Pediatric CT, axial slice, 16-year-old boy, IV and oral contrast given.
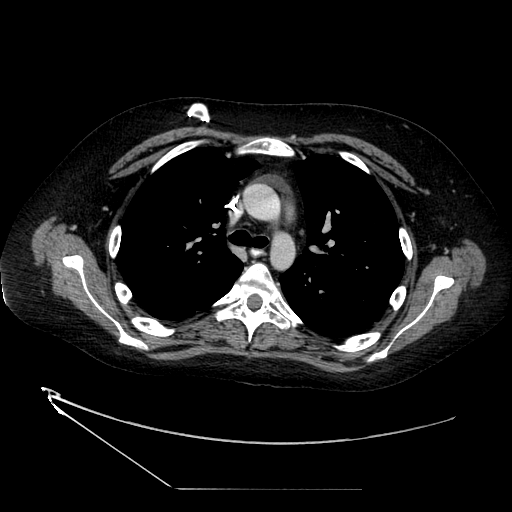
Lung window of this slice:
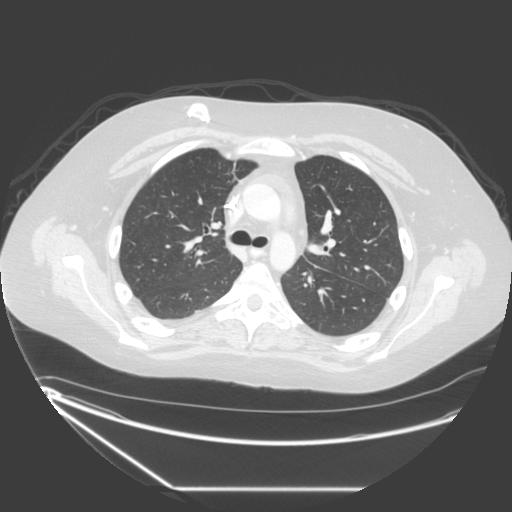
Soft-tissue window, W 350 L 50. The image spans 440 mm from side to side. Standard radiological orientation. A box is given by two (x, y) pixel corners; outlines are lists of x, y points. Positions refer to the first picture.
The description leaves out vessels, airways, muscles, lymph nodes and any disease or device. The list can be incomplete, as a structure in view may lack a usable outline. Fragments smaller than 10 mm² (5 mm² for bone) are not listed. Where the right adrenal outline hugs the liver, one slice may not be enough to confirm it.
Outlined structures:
- Spinal canal: (247, 294)-(261, 310)
- Right lung: outline (196, 148) (214, 148) (229, 160) (245, 158) (257, 164) (237, 181) (223, 204) (225, 246) (243, 267) (229, 290) (209, 306) (180, 319) (161, 319) (151, 314) (134, 296) (120, 270) (118, 253) (122, 241) (122, 220) (136, 193) (157, 170) with a hole (213, 221) (220, 221) (222, 225) (215, 230) (211, 227) with a hole (198, 235) (202, 240) (185, 252) (183, 244)
- Left lung: outline (317, 154) (338, 158) (376, 182) (395, 214) (403, 255) (401, 278) (379, 314) (365, 328) (348, 335) (325, 335) (309, 327) (290, 306) (280, 282) (280, 277) (306, 250) (328, 256) (326, 250) (336, 243) (331, 237) (320, 245) (308, 241) (304, 199) (294, 165) with a hole (328, 210) (332, 212) (332, 228) (323, 234) (320, 230) with a hole (320, 288) (326, 292) (321, 299) (317, 292)
- Esophagus: (249, 248)-(264, 257)
- Bones: outline (69, 255) (81, 256) (84, 262) (82, 269) (84, 279) (86, 282) (86, 287) (98, 305) (115, 320) (129, 336) (143, 342) (147, 346) (146, 349) (143, 347) (123, 343) (119, 340) (120, 335) (118, 328) (107, 316) (94, 305) (84, 289) (78, 272) (75, 269) (66, 267) (64, 265) (62, 258) (64, 256); (108, 226)-(121, 257); (115, 283)-(131, 304); outline (137, 316) (154, 319) (164, 328) (171, 329) (173, 330) (173, 332) (166, 336) (153, 336) (147, 334) (138, 329) (132, 322) (132, 320); outline (186, 142) (199, 143) (190, 149) (173, 156) (153, 171) (152, 170) (152, 168) (157, 162) (169, 151) (180, 144); outline (257, 264) (266, 266) (274, 287) (300, 322) (285, 328) (280, 328) (271, 322) (262, 322) (254, 329) (251, 339) (248, 340) (248, 330) (240, 319) (235, 317) (217, 319) (216, 314) (230, 304) (214, 304) (231, 290) (245, 269) with a hole (253, 293) (257, 293) (262, 298) (264, 306) (260, 311) (253, 312) (247, 306) (249, 296); (239, 137)-(293, 155); outline (372, 332) (377, 332) (379, 334) (377, 340) (362, 350) (358, 350) (356, 352) (349, 352) (336, 347) (344, 345) (353, 336); outline (341, 152) (347, 152) (359, 158) (368, 169) (368, 171) (365, 171) (342, 157) (340, 153); outline (437, 275) (445, 275) (451, 277) (454, 280) (454, 282) (448, 288) (441, 289) (434, 296) (431, 305) (425, 313) (413, 325) (405, 329) (395, 339) (396, 340) (388, 348) (385, 357) (368, 361) (374, 353) (380, 352) (386, 348) (390, 344) (393, 336) (402, 328) (412, 322) (423, 311) (432, 295) (434, 280); (389, 286)-(405, 310); (399, 229)-(412, 258)
- Skin surface: outline (182, 96) (263, 104) (354, 104) (405, 118) (432, 133) (463, 164) (490, 200) (510, 235) (510, 289) (501, 319) (483, 335) (417, 375) (382, 389) (357, 392) (132, 373) (102, 363) (20, 320) (2, 297) (0, 253) (21, 207) (61, 160) (96, 127) (134, 106)